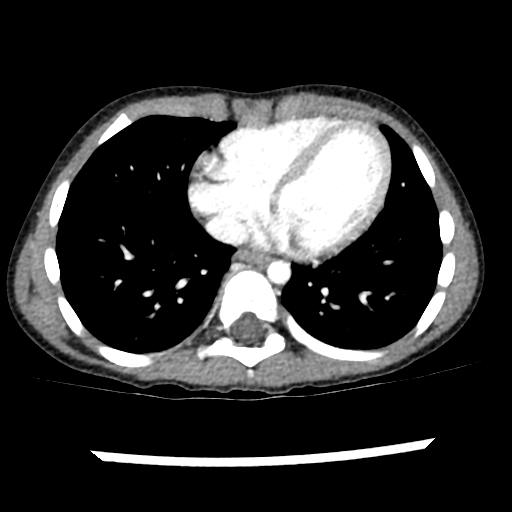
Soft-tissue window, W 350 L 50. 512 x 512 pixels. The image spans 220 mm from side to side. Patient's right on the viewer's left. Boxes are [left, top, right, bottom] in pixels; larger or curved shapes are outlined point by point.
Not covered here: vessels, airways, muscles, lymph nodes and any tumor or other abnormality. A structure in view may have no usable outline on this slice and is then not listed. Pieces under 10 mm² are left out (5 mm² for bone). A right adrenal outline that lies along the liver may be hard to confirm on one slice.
Axial CT image, 3 y, female, contrast-enhanced.
Anatomy:
- Right lung: outline 149,116 200,118 216,124 229,122 233,125 196,155 185,183 187,209 193,221 214,242 229,247 231,252 205,314 184,337 158,349 141,345 121,349 95,335 68,300 62,284 56,242 68,193 86,163 119,132 with a hole 116,239 123,241 136,255 133,262 125,262 121,258 with a hole 183,275 190,275 192,280 181,291 186,299 179,306 175,302 173,285 with a hole 116,277 127,281 112,293 112,282 with a hole 148,287 156,289 162,308 152,320 143,320 141,314 149,312 153,299 141,298 139,293
- Heart: outline 309,116 361,120 375,127 384,137 390,154 390,170 383,200 372,220 347,245 327,257 313,260 248,249 211,236 196,220 188,197 190,175 201,154 236,130
- Vertebral canal: [234, 315, 262, 343]
- Esophagus: [237, 250, 269, 263]
- Left lung: outline 386,129 394,132 409,149 437,213 441,258 435,284 417,320 391,341 373,345 360,337 340,335 338,341 332,342 331,333 316,335 304,328 284,304 282,293 295,268 315,271 335,258 342,260 342,253 370,230 386,206 392,181 392,148 with a hole 386,257 398,259 392,266 375,265 with a hole 392,280 395,289 408,294 385,302 381,298 391,288 with a hole 321,285 330,287 330,298 340,303 344,310 334,312 319,305 with a hole 360,289 376,290 369,298 377,312 375,314 367,315 367,310 355,297
- Bone: [44, 248, 59, 283]; [49, 181, 68, 225]; [58, 297, 81, 334]; [99, 114, 130, 142]; outline 101,347 107,347 131,354 145,356 149,359 149,363 146,365 136,367 119,365 106,358 100,352; outline 272,333 276,333 283,338 283,348 280,351 260,360 252,366 245,365 239,360 228,355 210,355 206,353 201,357 198,354 211,346 216,341 223,338 229,339 232,344 237,347 260,348 264,346 267,337; [220, 270, 276, 327]; outline 289,317 291,317 293,321 305,333 328,346 343,350 378,353 380,355 369,360 343,360 332,358 318,353 299,341 292,334 287,322; [413, 146, 434, 186]; [416, 292, 444, 334]; [438, 253, 454, 286]; [439, 211, 454, 243]
- Body surface (skin): outline 304,84 350,86 390,100 423,130 457,179 477,225 484,273 473,310 446,342 387,375 268,395 122,384 64,365 26,334 17,322 4,291 10,255 50,169 71,138 94,114 119,98 151,88 205,86 262,91